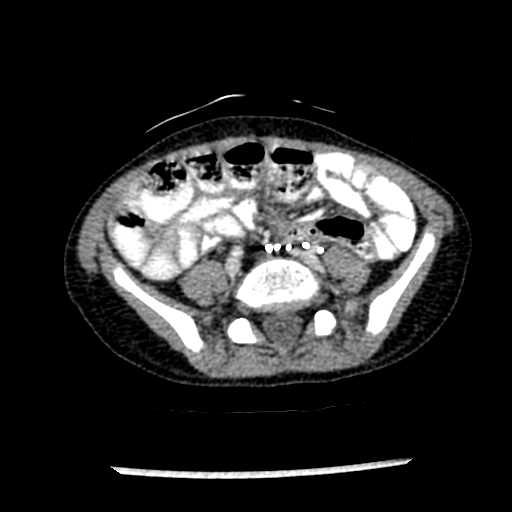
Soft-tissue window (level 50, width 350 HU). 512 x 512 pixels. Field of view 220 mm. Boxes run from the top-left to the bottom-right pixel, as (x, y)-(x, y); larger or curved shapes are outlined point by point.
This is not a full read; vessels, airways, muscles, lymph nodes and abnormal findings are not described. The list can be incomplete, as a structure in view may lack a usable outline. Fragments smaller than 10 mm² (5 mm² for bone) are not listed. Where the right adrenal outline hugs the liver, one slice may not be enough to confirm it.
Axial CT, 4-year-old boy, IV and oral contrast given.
On this slice:
| Label | Position |
|---|---|
| Small bowel | outline (199, 195) (254, 196) (258, 210) (256, 226) (246, 237) (221, 239) (195, 264) (169, 279) (153, 279) (140, 273) (120, 255) (107, 233) (108, 219) (121, 201) (127, 202) (149, 226) (161, 229) (179, 218); (297, 208)-(326, 220); outline (329, 151) (351, 154) (368, 161) (402, 189) (415, 217) (415, 233) (406, 251) (390, 259) (380, 258) (369, 221) (362, 213) (321, 197) (308, 200) (318, 174) (316, 158) (320, 153) |
| Large bowel | outline (256, 139) (313, 148) (315, 169) (311, 185) (302, 197) (284, 205) (285, 214) (298, 223) (335, 214) (358, 219) (373, 240) (375, 254) (372, 259) (361, 259) (345, 244) (331, 238) (277, 239) (273, 225) (261, 213) (262, 193) (258, 190) (234, 189) (217, 193) (199, 190) (178, 215) (161, 226) (151, 223) (127, 195) (133, 177) (152, 164) |
| Bone | outline (118, 267) (121, 268) (126, 275) (148, 295) (171, 308) (183, 312) (191, 318) (195, 325) (197, 334) (202, 342) (201, 347) (197, 351) (194, 351) (185, 345) (178, 333) (168, 321) (116, 281) (114, 270); (228, 318)-(256, 343); outline (277, 261) (294, 262) (306, 267) (316, 282) (317, 286) (314, 292) (306, 299) (274, 301) (263, 303) (259, 306) (251, 306) (237, 297) (238, 290) (249, 274) (264, 264); (314, 310)-(335, 335); outline (426, 233) (433, 236) (433, 247) (400, 294) (389, 314) (385, 325) (375, 334) (369, 331) (367, 327) (372, 302) (379, 295) (388, 290) (403, 275) (414, 258) |
| Body surface (skin) | outline (229, 114) (286, 115) (316, 120) (405, 162) (434, 180) (455, 199) (469, 227) (469, 264) (453, 310) (427, 343) (395, 364) (348, 379) (270, 388) (215, 388) (183, 385) (154, 376) (118, 356) (99, 339) (74, 306) (64, 278) (66, 242) (79, 211) (112, 173) (166, 134) (200, 120) |